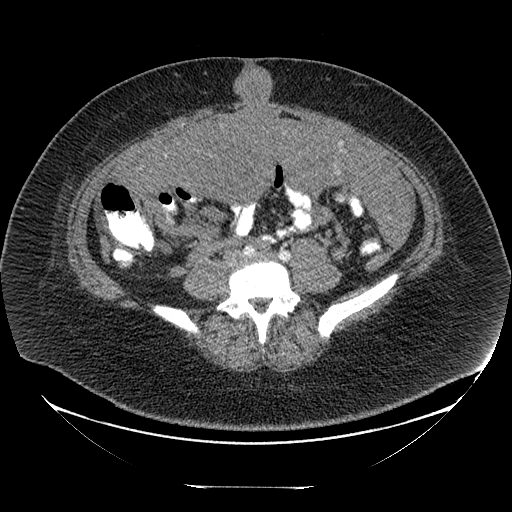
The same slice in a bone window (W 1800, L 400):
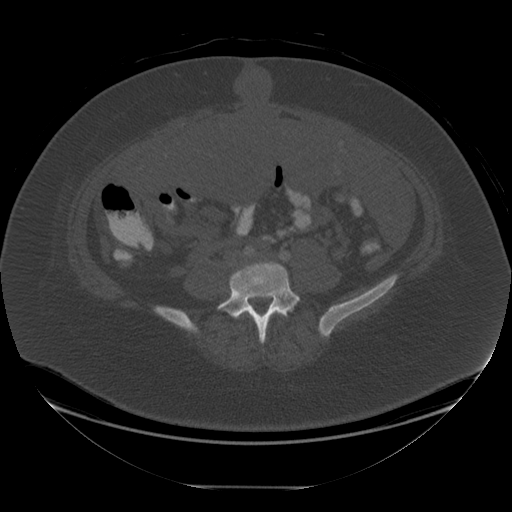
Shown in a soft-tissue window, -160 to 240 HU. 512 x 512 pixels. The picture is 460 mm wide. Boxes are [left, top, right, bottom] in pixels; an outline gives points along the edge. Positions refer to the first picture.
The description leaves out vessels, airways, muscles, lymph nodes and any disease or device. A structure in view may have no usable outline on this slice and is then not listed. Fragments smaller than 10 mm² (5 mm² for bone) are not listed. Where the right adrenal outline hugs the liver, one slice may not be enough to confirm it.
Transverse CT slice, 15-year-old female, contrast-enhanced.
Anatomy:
- Large intestine: outline 109,181 124,184 133,191 155,236 150,252 147,255 135,257 132,264 127,268 118,268 112,261 111,256 116,240 110,232 106,215 99,205 100,190; outline 337,190 345,190 358,196 364,209 364,214 359,217 355,217 350,206 346,202 336,201 333,199 332,197; [358, 236, 381, 256]
- Small intestine: outline 176,185 180,185 188,189 199,199 189,207 183,207 177,200 176,212 171,218 169,218 158,202 157,194 160,191 172,188; [228, 200, 257, 236]; outline 275,163 280,163 283,166 286,182 291,188 306,194 311,198 313,203 314,224 310,229 294,233 275,243 265,243 258,238 261,233 273,233 275,230 292,220 291,211 293,204 285,197 281,189 275,190 272,187
- Bones: outline 157,306 172,308 184,312 197,328 197,330 193,331 186,329 165,318 155,311 155,308; outline 259,262 274,262 281,265 287,273 290,289 300,299 292,310 286,313 287,315 274,313 270,317 263,343 259,340 254,320 247,312 236,318 217,307 230,296 230,277 237,270 with a hole 255,296 273,299 263,314 257,313 248,302 249,298; outline 395,274 396,279 393,285 382,296 369,305 343,318 334,326 327,336 321,334 318,328 320,318 331,306 359,296
- Skin surface: outline 210,56 304,58 350,68 402,93 442,127 484,194 511,266 511,287 500,331 488,362 475,377 351,423 288,433 229,433 171,425 130,413 22,356 2,296 0,252 15,201 40,155 61,127 107,88 158,66